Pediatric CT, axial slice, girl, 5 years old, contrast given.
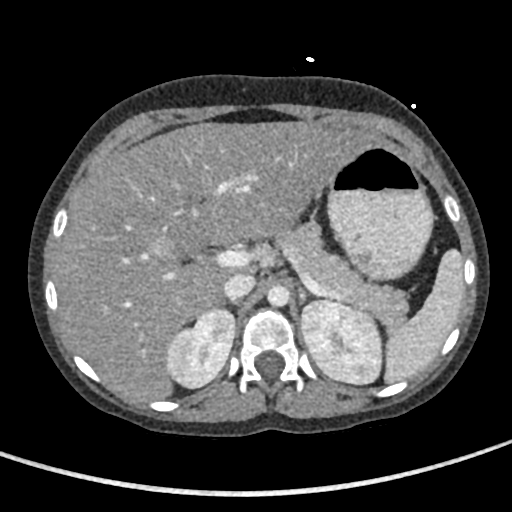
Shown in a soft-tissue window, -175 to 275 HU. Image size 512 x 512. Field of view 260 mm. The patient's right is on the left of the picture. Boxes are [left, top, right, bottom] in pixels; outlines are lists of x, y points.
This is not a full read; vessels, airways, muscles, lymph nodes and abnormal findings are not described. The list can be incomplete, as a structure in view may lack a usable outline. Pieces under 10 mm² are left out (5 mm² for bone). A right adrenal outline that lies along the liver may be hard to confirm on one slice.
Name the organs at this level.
Spinal canal, liver, spleen, stomach, pancreas, right kidney and left kidney.
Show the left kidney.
Outline 316,300 360,310 372,319 379,334 382,354 379,373 372,382 354,384 339,381 329,377 317,365 306,345 301,327 304,307.
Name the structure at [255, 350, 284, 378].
Spinal canal.
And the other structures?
- Liver: outline 270,122 308,122 353,130 393,142 399,146 400,152 375,143 360,148 333,171 325,187 311,199 289,230 256,241 240,241 223,249 215,259 219,267 247,266 249,273 232,275 224,284 225,303 205,310 183,325 169,340 164,363 172,393 156,400 134,399 125,395 107,382 78,348 58,297 56,273 60,249 82,184 95,170 116,156 145,140 181,127
- Spleen: outline 451,250 456,250 461,255 463,268 462,300 457,316 441,348 421,371 406,379 387,382 387,341 419,311 432,293 442,259
- Stomach: outline 370,146 391,150 415,169 433,214 431,233 420,258 407,273 390,280 370,277 353,264 336,239 327,210 328,187 334,173 349,158
- Pancreas: outline 306,222 315,222 319,226 324,250 341,256 365,278 407,294 407,318 389,335 383,323 372,314 350,305 317,282 310,274 299,249 278,249 275,246 274,238 277,235 290,232
- Right kidney: outline 214,308 225,308 232,314 234,320 232,344 218,373 205,385 188,389 170,376 166,367 167,349 178,331 182,328 191,328 203,313
- Bones: [46, 282, 57, 309]; [53, 210, 66, 236]; [75, 356, 98, 380]; [151, 401, 177, 411]; [229, 357, 238, 375]; outline 268,310 281,315 287,321 291,328 297,358 299,359 305,354 315,375 314,378 309,376 298,365 296,373 302,382 300,390 298,390 296,379 282,380 280,378 285,367 285,359 274,348 263,349 254,356 253,365 260,378 258,380 247,380 245,391 240,389 244,374 241,352 244,346 243,338 246,325 253,316; [378, 382, 406, 396]; [442, 329, 458, 353]; [445, 197, 459, 220]; [464, 260, 474, 283]
- Skin surface: outline 209,74 315,75 368,84 411,109 444,149 467,186 481,220 489,261 489,288 481,327 467,357 450,381 430,399 395,417 322,435 264,432 235,439 176,437 153,433 102,411 81,396 60,372 40,337 28,293 28,253 40,204 80,139 106,111 152,86